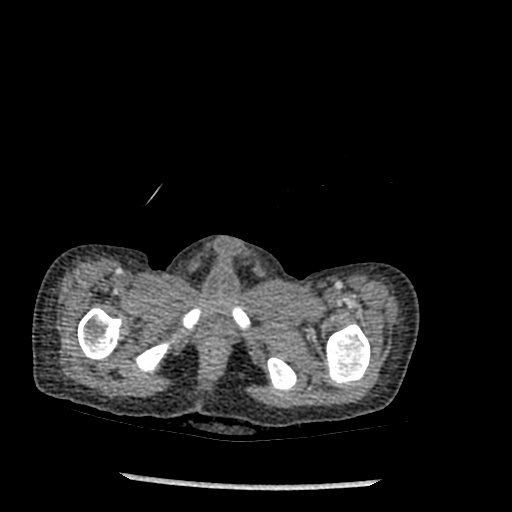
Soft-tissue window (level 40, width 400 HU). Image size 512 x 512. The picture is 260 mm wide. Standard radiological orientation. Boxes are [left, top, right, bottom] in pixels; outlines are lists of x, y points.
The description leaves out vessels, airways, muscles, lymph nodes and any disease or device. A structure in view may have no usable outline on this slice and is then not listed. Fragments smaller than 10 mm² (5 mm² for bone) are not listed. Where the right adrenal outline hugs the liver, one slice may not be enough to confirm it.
Transverse CT slice, 3-year-old boy, IV and oral contrast given.
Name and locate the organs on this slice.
Rectum: [194, 325, 233, 363]
Right proximal femur: [78, 308, 121, 359]
Left proximal femur: [326, 324, 369, 381]
Other bones: outline 162,344 165,344 167,346 166,350 153,369 143,370 139,367 136,359 147,350; [184, 309, 199, 328]; [233, 308, 249, 327]; [267, 357, 295, 389]; [328, 376, 338, 385]
Outer skin contour: outline 215,235 231,236 254,244 296,275 363,262 382,263 400,271 415,291 419,325 407,370 390,402 377,411 346,421 262,434 231,435 107,413 58,399 39,387 32,362 33,312 42,280 61,254 81,245 106,244 131,248 156,264 164,264 192,243